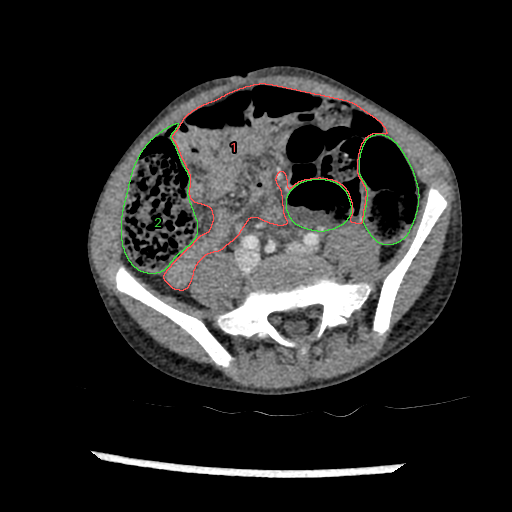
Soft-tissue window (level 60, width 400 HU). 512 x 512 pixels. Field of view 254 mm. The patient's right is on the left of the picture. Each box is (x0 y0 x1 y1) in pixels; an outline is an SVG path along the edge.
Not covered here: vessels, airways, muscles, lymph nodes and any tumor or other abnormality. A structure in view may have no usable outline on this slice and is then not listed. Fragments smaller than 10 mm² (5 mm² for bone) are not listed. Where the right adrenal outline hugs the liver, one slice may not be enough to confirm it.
Axial CT image, 9 y, male, IV contrast given.
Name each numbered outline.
1: small intestine
2: large intestine
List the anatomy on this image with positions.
[{"structure": "large intestine", "location": ["outline M175 123L178 125L170 137L189 176L187 194L197 220V234L164 270L147 273L134 267L124 252L122 210L132 169L140 152L156 134Z", "outline M311 179H325L336 182L346 191L351 205V213L343 224L333 229L317 231L301 227L291 220L286 210L287 194L298 183Z", "outline M375 134L388 136L397 143L413 170L418 187V206L413 223L407 235L393 244L377 242L363 223L367 189L359 174V157L365 140Z"]},
{"structure": "small intestine", "location": ["outline M259 83L347 100L385 127L387 133H373L366 137L358 154L357 172L366 190L362 222L350 221L352 203L346 189L338 182L311 178L299 181L289 189L286 176L280 171L275 179L281 190L287 223L277 225L257 217L249 218L232 241L222 249L206 254L197 263L187 288L174 289L164 280V273L200 235L209 230L213 215L208 206L190 198V175L172 135L183 118L197 107L239 88Z"]},
{"structure": "bones", "location": ["outline M121 268L162 302L199 320L229 355L230 360L228 365L224 366L214 361L191 334L169 317L140 300L120 291L116 286V274Z", "outline M322 280L339 285H366L369 291L361 305L345 318L344 323L328 325L320 334L324 310L320 303L275 310L267 315L268 322L291 345H284L269 334L254 333L248 336L229 333L218 322L221 316L240 307L252 293L290 292L300 287L312 286Z", "outline M432 189L438 191L445 200L446 205L405 271L393 301L389 324L385 331L380 333L374 329V320L384 281L409 250L422 220L429 192Z"]},
{"structure": "skin surface", "location": ["outline M273 67L303 68L332 78L429 139L448 161L457 182L462 244L451 293L436 319L415 340L386 360L340 383L297 393L264 395L189 383L164 373L141 357L119 332L104 305L90 268L88 234L96 203L112 170L169 103L202 83Z"]}]